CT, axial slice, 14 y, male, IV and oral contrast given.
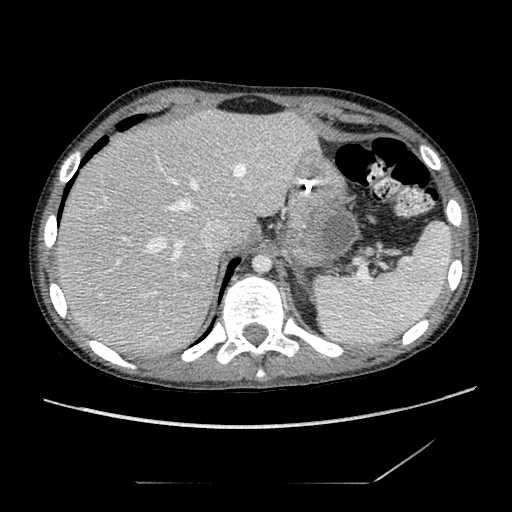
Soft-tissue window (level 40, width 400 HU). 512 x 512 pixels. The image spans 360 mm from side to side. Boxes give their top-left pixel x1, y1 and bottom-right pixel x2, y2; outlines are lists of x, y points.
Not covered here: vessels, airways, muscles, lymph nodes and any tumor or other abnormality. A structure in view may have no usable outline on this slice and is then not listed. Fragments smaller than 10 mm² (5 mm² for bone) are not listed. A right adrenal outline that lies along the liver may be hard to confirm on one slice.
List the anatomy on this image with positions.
The spinal canal is at x1=244 y1=324 x2=266 y2=343. Right lung at outline [102, 138, 106, 138, 106, 143, 102, 145, 89, 158, 86, 159, 87, 154, 93, 148, 93, 146]; x1=118 y1=116 x2=140 y2=129; x1=227 y1=261 x2=237 y2=277. Liver: outline [209, 110, 247, 115, 297, 113, 316, 133, 321, 150, 310, 151, 298, 161, 279, 209, 270, 216, 255, 217, 259, 229, 256, 243, 252, 247, 221, 254, 209, 309, 193, 337, 184, 345, 157, 355, 122, 352, 81, 327, 64, 295, 57, 268, 57, 238, 68, 195, 86, 164, 125, 131, 141, 124, 174, 122]. The spleen is at outline [435, 221, 442, 222, 449, 229, 451, 248, 443, 286, 431, 306, 403, 332, 377, 343, 346, 343, 325, 334, 318, 317, 314, 279, 351, 274, 368, 280, 396, 271, 408, 260, 425, 226]. Stomach at outline [312, 152, 327, 157, 342, 175, 347, 187, 345, 206, 326, 213, 319, 221, 317, 241, 332, 259, 332, 263, 326, 267, 307, 267, 292, 260, 286, 254, 282, 238, 295, 171, 300, 162]. The pancreas is at x1=319 y1=210 x2=363 y2=257. Large intestine at outline [385, 136, 404, 142, 429, 170, 440, 196, 433, 210, 412, 218, 399, 217, 386, 205, 374, 200, 366, 187, 351, 184, 340, 171, 334, 160, 334, 153, 340, 146]. Bones: x1=44 y1=215 x2=56 y2=246; x1=50 y1=284 x2=66 y2=316; outline [76, 153, 79, 155, 79, 162, 77, 168, 66, 181, 62, 181, 60, 179, 60, 172, 62, 166, 71, 156, 73, 156]; outline [92, 340, 97, 341, 113, 350, 125, 362, 132, 365, 133, 367, 113, 363, 98, 355, 89, 344]; outline [249, 277, 261, 278, 274, 285, 279, 293, 283, 311, 281, 333, 295, 342, 297, 349, 292, 355, 272, 349, 265, 349, 261, 353, 242, 351, 226, 363, 221, 363, 217, 356, 228, 340, 226, 333, 225, 339, 216, 342, 195, 359, 185, 361, 182, 358, 184, 352, 205, 339, 218, 323, 224, 331, 226, 330, 223, 311, 228, 291, 236, 283] with a hole [256, 321, 268, 329, 267, 337, 257, 348, 242, 335, 242, 328]; x1=257 y1=370 x2=263 y2=376; outline [289, 319, 291, 319, 299, 328, 304, 331, 330, 343, 334, 343, 341, 348, 341, 353, 337, 356, 327, 356, 318, 351, 300, 336, 293, 333, 285, 333, 284, 329]; outline [422, 320, 426, 320, 428, 323, 426, 329, 414, 340, 405, 344, 403, 342, 404, 334, 410, 328]; outline [422, 146, 428, 148, 436, 155, 440, 162, 440, 166, 438, 169, 430, 167, 425, 162, 422, 157]; x1=446 y1=200 x2=461 y2=225; x1=447 y1=260 x2=462 y2=289. Skin surface at outline [163, 80, 347, 90, 388, 104, 420, 127, 456, 168, 471, 196, 477, 217, 479, 243, 473, 280, 461, 309, 447, 330, 428, 348, 386, 371, 335, 383, 285, 389, 228, 389, 211, 393, 178, 391, 111, 377, 74, 355, 49, 326, 34, 294, 29, 244, 36, 206, 61, 154, 100, 111, 134, 88].